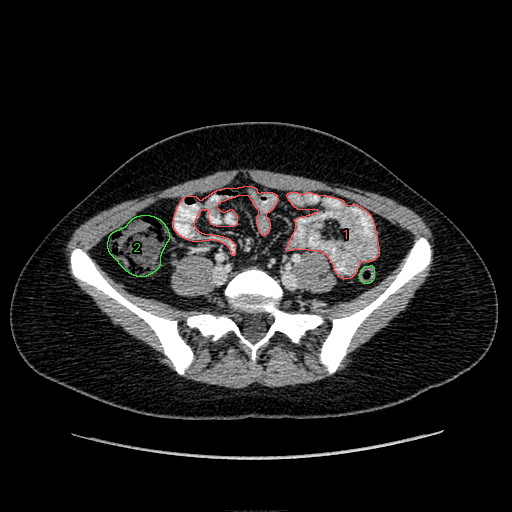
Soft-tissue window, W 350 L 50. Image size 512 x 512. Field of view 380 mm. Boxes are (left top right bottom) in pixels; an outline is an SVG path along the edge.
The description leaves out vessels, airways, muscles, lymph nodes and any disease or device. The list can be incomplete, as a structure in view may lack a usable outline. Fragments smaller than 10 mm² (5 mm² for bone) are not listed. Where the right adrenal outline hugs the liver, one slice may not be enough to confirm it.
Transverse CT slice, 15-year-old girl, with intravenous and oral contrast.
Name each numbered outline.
1: small intestine
2: large intestine
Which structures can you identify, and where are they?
Small intestine: outline M243 186H252L259 193L272 192L277 195L276 204L266 214L270 228L265 235H262L258 229L256 223L258 210L247 195H238L217 204V207L223 212L229 209L235 212L237 223L233 226L211 224L207 209L201 210L194 221L195 227L200 232L223 236L233 241L235 244L233 255L229 248L218 240L192 241L182 237L173 229L174 213L179 202L185 196H196L201 200L216 190Z; outline M289 192L326 195L341 199L347 205L357 204L365 209L373 219L379 255L371 261H362L352 277L342 278L322 252L297 248L286 250L295 228L294 220L317 211L294 207L286 196Z; about 45.9 cm² on this slice
Large intestine: outline M140 215H150L160 219L169 232V239L160 256L159 267L146 276H136L126 271L109 253L107 248L109 235L124 227L132 218Z; (359 265 374 283); about 16.7 cm² on this slice
Skeleton: outline M76 249L83 252L100 275L130 303L155 316L176 322L178 335L192 353L191 361L183 373H179L176 370L173 362L165 353L156 333L144 319L116 299L74 275L71 267V255Z; outline M276 311L288 315H314L319 317L322 321L315 327L306 329L296 342L287 334L276 330L266 341L255 349V357L253 359L252 348L244 343L232 329L228 330L215 340L213 334L204 335L198 327H192L187 322L189 317L202 314H208L216 320L223 317L227 318L236 325L240 335L254 346L270 329L276 319Z; (225 270 282 298); outline M422 238L429 245V263L391 293L362 321L354 332L346 352L336 369L330 372L322 361L320 354L324 342L332 330V321L350 316L376 300L397 277L415 244Z
Outer skin contour: outline M236 122H282L336 136L370 155L443 213L471 243L493 282L497 324L485 354L449 383L400 405L349 417L309 420L174 421L144 417L83 397L34 371L16 344L10 306L22 269L48 233L118 167L148 146L187 130Z